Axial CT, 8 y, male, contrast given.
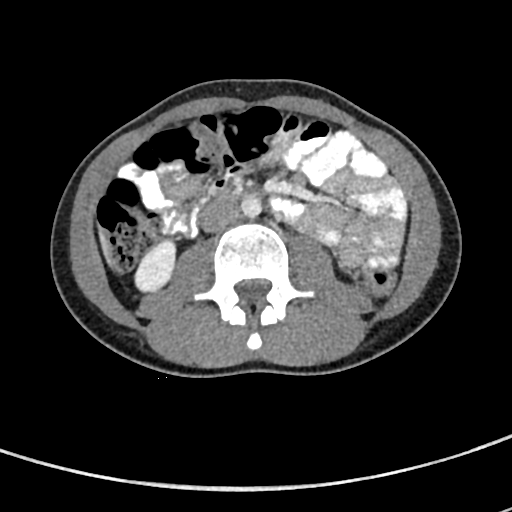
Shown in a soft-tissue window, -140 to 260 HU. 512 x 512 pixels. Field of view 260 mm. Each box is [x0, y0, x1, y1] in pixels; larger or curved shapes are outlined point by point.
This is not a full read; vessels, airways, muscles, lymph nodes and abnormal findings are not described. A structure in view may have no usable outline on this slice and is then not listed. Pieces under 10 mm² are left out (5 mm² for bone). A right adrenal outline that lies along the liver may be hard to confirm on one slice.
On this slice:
Large intestine: outline 113,178 132,181 139,190 142,204 159,215 162,220 159,229 161,238 133,267 125,271 118,271 114,267 96,212 98,201; outline 256,104 278,108 282,123 271,138 269,149 253,160 203,173 190,173 179,158 154,169 140,168 132,160 137,146 160,130 187,124 203,114 238,112; [364, 268, 397, 300]. Liver: outline 98,225 109,256 112,266 111,267 109,266 106,260 101,246 98,234. The small intestine is at outline 291,113 304,119 322,120 332,130 347,130 392,173 403,191 407,206 403,248 395,265 373,267 363,272 349,269 335,249 292,227 279,213 271,211 266,201 271,196 325,204 352,215 362,211 323,192 296,170 280,167 230,176 225,185 228,192 212,198 197,213 198,233 192,239 185,239 182,235 166,236 162,231 162,215 144,203 138,184 117,174 120,167 129,162 140,170 153,171 176,160 190,175 208,174 202,189 182,203 188,211 198,199 208,195 212,183 229,168 258,160 267,154 286,116. The right kidney is at [134, 241, 175, 291]. Bones at outline 249,224 264,226 278,235 287,253 290,285 299,292 313,293 311,296 291,298 285,305 284,317 271,324 261,322 261,313 266,306 271,305 266,296 272,283 266,278 244,278 234,284 233,289 238,297 235,305 245,314 245,323 242,325 224,320 219,305 213,299 195,298 197,294 208,292 215,283 214,255 222,236 233,228; [247, 333, 261, 349]. Skin surface at outline 219,79 291,79 327,88 399,130 434,166 449,192 459,221 459,268 440,308 404,342 370,361 333,373 244,373 194,378 156,371 119,355 89,334 70,313 52,274 50,241 56,210 72,174 96,145 125,123 184,88.